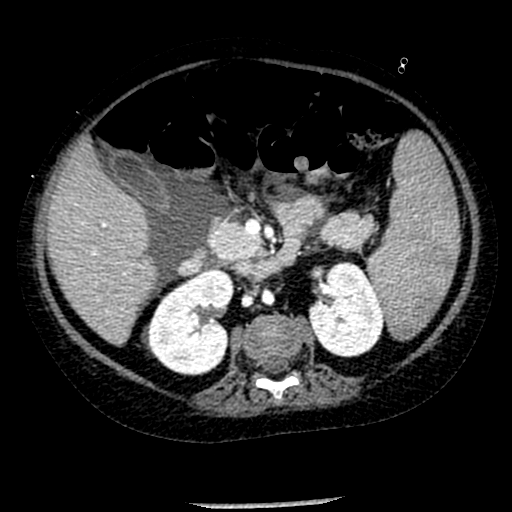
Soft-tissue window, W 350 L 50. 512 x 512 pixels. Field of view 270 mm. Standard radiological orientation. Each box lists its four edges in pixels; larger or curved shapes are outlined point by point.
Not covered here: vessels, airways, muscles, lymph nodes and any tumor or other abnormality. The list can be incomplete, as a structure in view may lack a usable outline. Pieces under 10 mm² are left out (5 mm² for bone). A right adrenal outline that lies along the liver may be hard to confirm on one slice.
Axial CT, 2 y, boy, with intravenous contrast.
Anatomy:
| Organ or tissue | Where |
|---|---|
| Liver | outline (85, 136) (96, 165) (141, 208) (146, 220) (147, 252) (156, 282) (138, 309) (123, 345) (109, 342) (80, 317) (60, 289) (48, 257) (46, 232) (52, 197) (66, 162); 40.1 cm² |
| Large intestine | outline (239, 60) (256, 60) (349, 78) (358, 87) (372, 88) (385, 101) (399, 104) (408, 112) (409, 123) (396, 139) (381, 147) (358, 149) (346, 137) (341, 107) (323, 98) (314, 99) (307, 113) (288, 129) (268, 123) (258, 131) (243, 132) (215, 118) (211, 143) (216, 167) (208, 178) (202, 180) (180, 175) (155, 161) (147, 152) (116, 147) (96, 133) (98, 121) (115, 104) (150, 82) (169, 75) (179, 76) (185, 81) (189, 72); 53.3 cm² |
| Gallbladder | outline (97, 137) (114, 148) (132, 151) (158, 179) (168, 197) (168, 211) (165, 215) (147, 205) (116, 179) (110, 168) (110, 153) (100, 143); 6.0 cm² |
| Right kidney | outline (208, 270) (225, 272) (231, 280) (233, 293) (227, 303) (217, 304) (213, 299) (203, 303) (198, 299) (186, 312) (191, 329) (185, 331) (184, 338) (188, 340) (197, 333) (195, 337) (199, 340) (206, 325) (219, 324) (227, 333) (225, 352) (219, 363) (208, 371) (200, 374) (179, 373) (165, 365) (153, 352) (149, 341) (150, 322) (161, 301) (171, 291); 15.4 cm² |
| Duodenum | left=178, top=247, right=208, bottom=275; left=231, top=255, right=284, bottom=283; 4.2 cm² |
| Pancreas | left=205, top=216, right=263, bottom=260; left=319, top=212, right=375, bottom=249; 9.7 cm² |
| Small intestine | outline (318, 99) (339, 109) (344, 137) (360, 155) (359, 165) (346, 178) (338, 178) (329, 170) (292, 175) (274, 174) (263, 168) (242, 172) (222, 155) (215, 144) (215, 120) (228, 129) (248, 135) (260, 132) (267, 125) (279, 126) (287, 132) (310, 112) (312, 103); outline (308, 193) (320, 194) (325, 199) (328, 207) (325, 214) (313, 222) (305, 241) (297, 252) (294, 264) (288, 266) (276, 254) (284, 242) (283, 231) (267, 201) (270, 198) (274, 198) (282, 203) (289, 204); 25.5 cm² |
| Spinal canal | left=260, top=353, right=288, bottom=375 |
| Left kidney | outline (343, 262) (355, 264) (362, 270) (376, 296) (382, 315) (382, 327) (375, 343) (364, 353) (353, 356) (341, 356) (328, 351) (316, 337) (309, 317) (309, 307) (313, 301) (333, 312) (331, 334) (333, 339) (342, 324) (349, 328) (354, 326) (341, 313) (358, 316) (369, 316) (374, 313) (371, 310) (349, 308) (337, 301) (355, 295) (339, 292) (327, 280) (330, 270) (336, 264); left=310, top=266, right=324, bottom=279; 12.0 cm² |
| Spleen | outline (411, 129) (424, 132) (443, 158) (456, 197) (460, 248) (450, 285) (433, 317) (410, 339) (398, 340) (390, 332) (366, 265) (370, 255) (382, 243) (390, 222) (389, 205) (396, 188) (392, 161) (400, 139); 36.1 cm² |
| Bones | outline (291, 376) (295, 377) (298, 382) (296, 384) (289, 385) (283, 389) (281, 391) (280, 397) (276, 397) (271, 390) (264, 387) (259, 387) (256, 384) (256, 381) (261, 378) (265, 378) (273, 382) (282, 382) |
| Skin surface | outline (232, 37) (263, 38) (301, 49) (343, 52) (396, 74) (447, 121) (469, 150) (483, 176) (493, 206) (498, 242) (497, 275) (489, 311) (471, 351) (454, 376) (436, 394) (405, 413) (367, 425) (221, 444) (186, 443) (153, 437) (117, 423) (92, 406) (54, 362) (28, 315) (16, 263) (19, 219) (34, 175) (58, 136) (90, 100) (140, 62) (183, 44) |